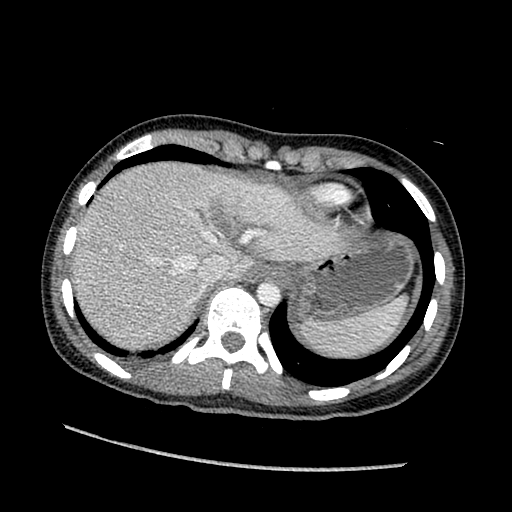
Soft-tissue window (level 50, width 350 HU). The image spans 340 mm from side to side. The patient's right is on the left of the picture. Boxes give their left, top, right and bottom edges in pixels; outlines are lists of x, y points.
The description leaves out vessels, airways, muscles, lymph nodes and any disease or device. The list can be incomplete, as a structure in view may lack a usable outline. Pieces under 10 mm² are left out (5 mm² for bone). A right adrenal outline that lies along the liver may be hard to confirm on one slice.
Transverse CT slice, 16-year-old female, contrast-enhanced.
Structures:
[{"structure": "liver", "location": ["outline (156, 162) (193, 164) (244, 180) (278, 183) (289, 191) (307, 216) (339, 232) (352, 244) (335, 253) (306, 261) (260, 260) (243, 275) (208, 286) (184, 329) (171, 340) (148, 349) (119, 347) (92, 326) (78, 304) (72, 281) (74, 248) (84, 215) (99, 191) (122, 173)"]},
{"structure": "right lung", "location": ["outline (79, 315) (82, 316) (89, 326) (101, 338) (112, 346) (122, 351) (123, 353) (112, 353) (94, 342) (84, 329) (80, 321)", "outline (168, 144) (185, 146) (187, 148) (203, 152) (209, 155) (211, 158) (207, 163) (196, 163) (175, 159) (148, 161) (126, 167) (111, 174) (114, 167) (126, 158) (151, 150) (158, 146)", "left=144, top=352, right=152, bottom=356", "outline (191, 328) (191, 331) (188, 335) (178, 345) (168, 350) (161, 350) (178, 339)"]},
{"structure": "spinal canal", "location": ["outline (229, 331) (239, 333) (244, 339) (243, 345) (237, 350) (227, 350) (220, 341) (221, 335)"]},
{"structure": "esophagus", "location": ["outline (264, 261) (281, 262) (293, 267) (293, 282) (289, 285) (282, 285) (271, 280) (256, 279) (254, 276) (254, 271) (257, 266)"]},
{"structure": "left lung", "location": ["outline (358, 168) (372, 168) (394, 178) (425, 217) (433, 253) (433, 284) (418, 327) (380, 369) (339, 385) (319, 385) (297, 377) (282, 364) (270, 333) (270, 321) (279, 306) (285, 307) (285, 323) (291, 337) (310, 354) (333, 362) (363, 360) (383, 352) (398, 339) (412, 319) (424, 288) (424, 262) (416, 242) (409, 235) (385, 227) (376, 220) (366, 186) (352, 172)"]},
{"structure": "stomach", "location": ["outline (388, 237) (406, 242) (413, 255) (411, 273) (392, 298) (338, 319) (305, 321) (299, 317) (296, 272) (300, 268)"]},
{"structure": "spleen", "location": ["outline (402, 294) (407, 295) (407, 302) (396, 328) (382, 344) (369, 351) (351, 356) (328, 355) (314, 348) (302, 334) (301, 321) (326, 323) (343, 320) (375, 310)"]},
{"structure": "heart", "location": ["outline (319, 179) (338, 180) (360, 192) (369, 209) (372, 219) (371, 223) (353, 223) (351, 220) (352, 206) (328, 217) (319, 218) (311, 215) (304, 205) (302, 188) (306, 184)"]},
{"structure": "bones", "location": ["outline (65, 279) (70, 283) (72, 291) (73, 314) (71, 316) (64, 303) (61, 290) (62, 283)", "outline (71, 227) (74, 227) (76, 229) (76, 237) (73, 247) (66, 254) (63, 250) (63, 244) (66, 232)", "outline (89, 182) (94, 183) (94, 191) (86, 202) (81, 204) (78, 201) (79, 193) (82, 188)", "outline (97, 353) (109, 358) (124, 371) (127, 372) (130, 376) (120, 377) (107, 370) (95, 358) (94, 356)", "outline (147, 135) (151, 137) (150, 148) (121, 159) (117, 157) (120, 151) (127, 145)", "outline (228, 288) (243, 290) (256, 304) (261, 326) (257, 337) (263, 333) (267, 334) (281, 366) (280, 373) (270, 365) (267, 354) (257, 338) (257, 352) (267, 364) (263, 372) (258, 372) (248, 361) (240, 360) (232, 363) (215, 356) (206, 357) (195, 363) (190, 363) (187, 357) (178, 363) (172, 361) (174, 355) (190, 340) (196, 337) (198, 339) (195, 348) (201, 347) (206, 342) (209, 337) (207, 316) (211, 301) (219, 292) with a hole (229, 330) (238, 331) (245, 339) (243, 347) (231, 354) (224, 349) (220, 341) (220, 336)", "left=222, top=369, right=232, bottom=389", "left=266, top=162, right=279, bottom=168", "outline (333, 388) (346, 388) (348, 392) (343, 397) (331, 400) (317, 400) (311, 397) (309, 394) (309, 392) (312, 390) (323, 390)", "outline (406, 346) (409, 346) (410, 349) (406, 358) (401, 364) (385, 377) (376, 379) (378, 375) (386, 370) (389, 363)", "outline (404, 179) (417, 188) (425, 197) (432, 209) (434, 216) (433, 220) (429, 219) (426, 216) (406, 188) (402, 181)", "outline (433, 299) (436, 301) (437, 309) (433, 321) (427, 330) (424, 325) (424, 317) (428, 306)", "outline (437, 252) (443, 258) (445, 267) (445, 276) (441, 283) (438, 281) (436, 277) (434, 266) (434, 256)"]},
{"structure": "skin surface", "location": ["outline (171, 114) (215, 116) (275, 132) (359, 136) (392, 148) (428, 175) (447, 201) (457, 226) (463, 253) (465, 290) (453, 345) (437, 372) (419, 390) (397, 405) (359, 417) (318, 422) (278, 421) (199, 413) (184, 407) (137, 399) (85, 377) (62, 359) (46, 330) (40, 291) (44, 247) (58, 205) (78, 172) (103, 146) (136, 124)"]}]